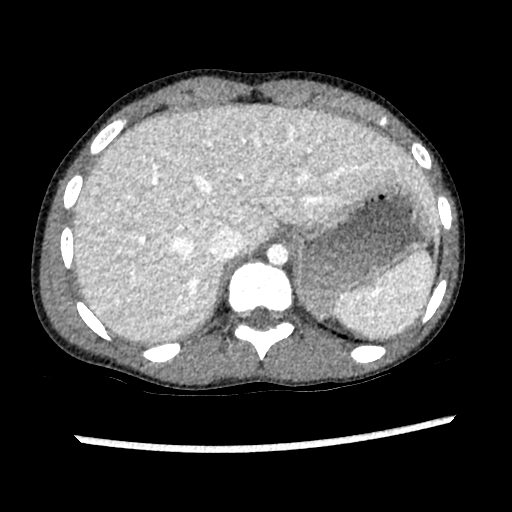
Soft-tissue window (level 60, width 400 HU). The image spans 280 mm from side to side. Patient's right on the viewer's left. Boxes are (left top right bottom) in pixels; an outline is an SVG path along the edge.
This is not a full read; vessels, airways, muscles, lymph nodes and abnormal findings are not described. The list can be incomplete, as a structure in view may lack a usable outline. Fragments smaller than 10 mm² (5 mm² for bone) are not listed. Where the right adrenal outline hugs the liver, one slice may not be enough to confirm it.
Axial CT, 9-year-old female, IV contrast given.
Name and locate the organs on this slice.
| Organ or tissue | Where |
|---|---|
| Liver | outline M230 104L310 108L344 116L379 131L407 152L422 171L437 208L439 238H434L426 214L414 196L398 187H380L316 223H280L265 242L243 257L227 262L219 275L213 308L206 321L194 332L164 343H140L120 337L90 308L78 280L74 217L86 177L101 154L136 124L165 112Z; 149.5 cm² |
| Spinal canal | (247 307 275 331) |
| Esophagus | (273 225 299 244); 1.2 cm² |
| Stomach | outline M383 188L404 191L415 199L427 220L431 240L368 284L342 293L333 302L331 315L320 321L303 306L296 292L295 243L300 231L305 226L324 222Z; 31.6 cm² |
| Spleen | outline M419 250H425L430 256L434 274L427 301L409 327L393 336L378 339L354 333L341 324L334 312V304L341 296L369 286Z; 16.1 cm² |
| Bones | (60 228 74 267); (63 175 82 208); outline M78 302L83 303L101 322L106 333L110 338L109 339H106L98 335L86 324L77 310Z; outline M118 120L125 121L116 136L103 149L97 153H92L91 145L96 136L106 126Z; (143 343 179 362); outline M256 262L270 265L284 273L291 290V303L286 308L274 310L257 305L249 310L236 311L231 306L229 286L232 276L243 265Z; outline M282 323H288L293 326L291 333L287 337L278 340L272 344L265 353L263 358L261 359L256 349L250 342L247 340L240 339L235 334L236 329L240 325H245L257 331H267L270 328H275Z; (351 345 385 363); (411 143 431 168); outline M442 280H444L446 283L442 300L431 317L426 321H423L427 304L434 290Z; (437 197 452 228) |
| Skin surface | outline M195 69L310 71L342 78L383 97L432 144L451 176L461 205L464 263L451 312L438 333L416 354L391 369L358 381L302 387L254 383L190 391L161 387L87 363L64 351L48 335L34 305L31 261L39 211L54 172L78 139L119 98L153 80Z |